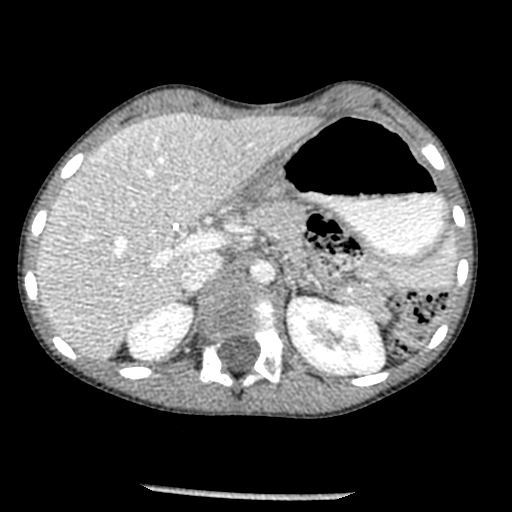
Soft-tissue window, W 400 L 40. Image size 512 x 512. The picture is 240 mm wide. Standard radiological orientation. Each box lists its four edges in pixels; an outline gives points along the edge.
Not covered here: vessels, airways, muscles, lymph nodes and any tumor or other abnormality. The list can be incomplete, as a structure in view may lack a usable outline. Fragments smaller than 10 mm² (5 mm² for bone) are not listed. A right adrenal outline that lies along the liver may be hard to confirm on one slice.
Transverse CT slice, 6-year-old boy, IV and oral contrast given.
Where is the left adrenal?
At left=285, top=272, right=296, bottom=293.
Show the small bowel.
Outline (450, 220) (453, 223) (455, 233) (457, 256) (457, 273) (455, 281) (450, 287) (403, 286) (394, 291) (390, 297) (371, 281) (356, 276) (356, 270) (365, 261) (368, 253) (381, 260) (394, 263) (419, 263) (427, 260) (440, 248).
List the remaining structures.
Vertebral canal: outline (237, 333) (243, 333) (254, 338) (259, 345) (261, 351) (259, 359) (251, 367) (244, 371) (236, 371) (230, 367) (225, 362) (220, 352) (221, 341) (226, 336)
Liver: outline (180, 111) (218, 119) (276, 115) (322, 116) (323, 119) (263, 164) (231, 199) (186, 226) (176, 237) (175, 246) (180, 252) (194, 254) (183, 265) (180, 281) (197, 292) (190, 299) (169, 299) (138, 315) (107, 357) (86, 357) (54, 327) (42, 304) (36, 257) (48, 216) (61, 189) (103, 142) (132, 124)
Stomach: outline (346, 112) (375, 116) (391, 124) (415, 148) (438, 181) (447, 206) (446, 223) (439, 243) (424, 258) (406, 261) (377, 255) (339, 216) (318, 203) (287, 197) (252, 197) (245, 192) (261, 170) (329, 119)
Pancreas: outline (272, 200) (291, 200) (301, 204) (305, 209) (305, 219) (300, 232) (301, 263) (298, 268) (267, 233) (253, 223) (244, 221) (244, 216) (251, 207); outline (347, 283) (355, 285) (364, 285) (376, 289) (391, 313) (390, 319) (386, 323) (382, 324) (366, 305) (362, 303) (345, 302) (333, 299) (336, 291) (341, 286)
Large bowel: outline (315, 207) (331, 213) (358, 241) (365, 252) (358, 265) (327, 281) (322, 279) (312, 267) (303, 234) (306, 216); outline (411, 289) (447, 290) (450, 294) (450, 302) (434, 330) (419, 348) (411, 352) (399, 352) (394, 349) (390, 340) (388, 326) (395, 318) (394, 299) (400, 293)
Right kidney: outline (170, 302) (184, 303) (194, 309) (191, 324) (184, 336) (169, 352) (160, 357) (151, 360) (140, 360) (133, 357) (127, 346) (128, 330) (131, 325) (148, 312)
Left kidney: outline (302, 295) (345, 304) (368, 315) (381, 337) (386, 358) (384, 365) (368, 374) (334, 374) (308, 362) (290, 337) (286, 317) (289, 302)
Bone: left=25, top=271, right=37, bottom=299; left=31, top=210, right=46, bottom=235; left=53, top=337, right=76, bottom=359; left=61, top=154, right=83, bottom=178; left=120, top=366, right=151, bottom=379; outline (212, 346) (214, 347) (215, 353) (221, 363) (220, 372) (222, 374) (226, 374) (229, 377) (231, 380) (230, 385) (225, 385) (210, 380) (204, 382) (200, 378) (200, 374) (203, 368) (204, 352) (206, 348); outline (263, 301) (266, 301) (271, 305) (273, 311) (270, 313) (273, 319) (270, 327) (274, 329) (282, 344) (281, 353) (279, 356) (280, 362) (278, 365) (279, 378) (276, 382) (274, 382) (261, 376) (251, 383) (245, 385) (244, 381) (248, 376) (260, 375) (254, 369) (254, 365) (261, 350) (255, 334) (262, 329) (264, 324) (261, 322) (259, 312) (255, 308); left=352, top=372, right=387, bottom=386; left=422, top=144, right=444, bottom=169; left=428, top=325, right=447, bottom=348; left=453, top=206, right=465, bottom=226; left=457, top=259, right=468, bottom=285
Body surface (skin): outline (342, 81) (362, 81) (379, 86) (411, 110) (446, 149) (471, 205) (477, 235) (473, 297) (458, 336) (436, 365) (409, 385) (365, 407) (332, 417) (302, 419) (187, 415) (153, 409) (82, 381) (46, 353) (28, 323) (20, 300) (17, 277) (20, 236) (28, 209) (43, 181) (65, 151) (88, 128) (129, 98) (161, 85) (190, 85) (234, 100) (267, 103) (295, 98)